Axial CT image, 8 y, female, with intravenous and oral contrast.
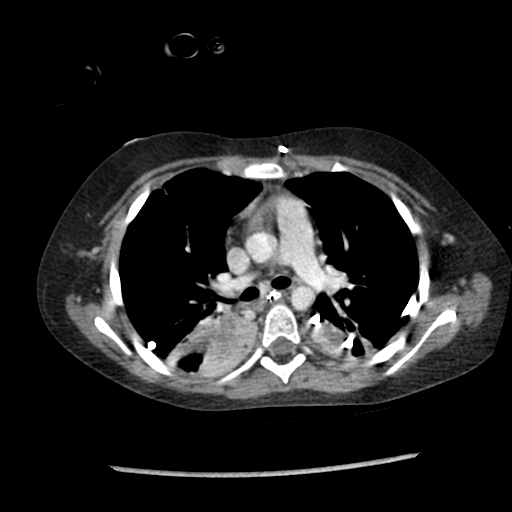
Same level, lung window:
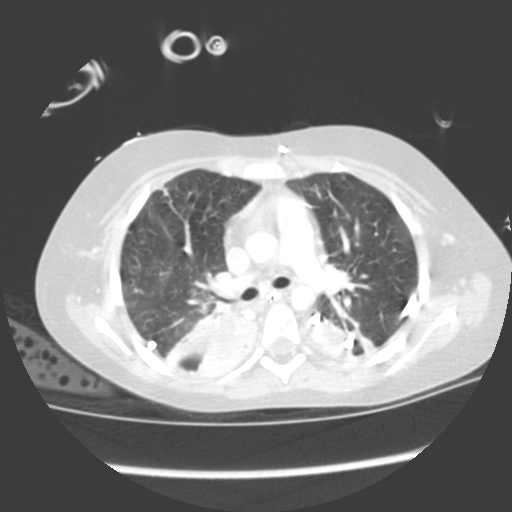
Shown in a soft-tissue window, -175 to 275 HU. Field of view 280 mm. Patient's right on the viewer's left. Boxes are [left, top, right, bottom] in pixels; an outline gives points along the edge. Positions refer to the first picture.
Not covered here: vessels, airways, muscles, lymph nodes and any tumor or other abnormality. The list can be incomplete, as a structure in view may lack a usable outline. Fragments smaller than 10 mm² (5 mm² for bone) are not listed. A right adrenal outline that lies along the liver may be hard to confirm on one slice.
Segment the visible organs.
| Structure | Location |
|---|---|
| Right lung | outline 196,168 250,180 259,184 260,189 232,215 225,227 226,270 214,275 208,272 205,282 195,282 199,288 211,292 204,301 195,298 187,301 198,304 202,316 162,356 156,343 152,339 146,340 128,315 120,278 120,254 130,223 150,195 155,190 162,190 166,196 168,191 164,186 167,182 with a hole 186,224 190,233 191,254 183,249; [181, 357, 199, 369] |
| Esophagus | [263, 289, 285, 306] |
| Spinal canal | [270, 336, 294, 357] |
| Left lung | outline 315,172 347,172 381,191 391,201 413,239 417,254 417,285 399,315 406,318 404,323 379,347 360,332 358,323 347,313 350,299 340,299 337,294 345,289 353,290 357,285 345,271 328,261 311,206 286,185 288,180 with a hole 342,231 350,243 347,251 343,249; outline 321,294 324,294 329,299 331,305 342,321 342,326 336,325 329,319 321,318 320,313 316,308 315,304 317,298; [345, 320, 352, 329]; [353, 341, 362, 355] |
| Skeleton | outline 97,317 100,317 108,325 130,352 128,354 111,337 97,328 94,323 94,320; [110, 262, 121, 303]; outline 146,189 148,195 141,207 131,220 124,223 124,220 128,214 130,207 136,199 146,191; outline 135,335 138,338 138,342 142,347 150,351 164,366 169,368 168,373 166,374 157,372 141,357 134,343; outline 258,348 261,349 261,353 251,365 233,377 224,379 229,374 244,365 252,357; [244, 163, 283, 177]; outline 298,354 302,354 305,358 290,373 286,382 284,382 278,375 261,363 261,359 263,357 268,357 279,366 285,365 292,361; [262, 305, 299, 346]; [332, 163, 345, 170]; outline 399,340 404,341 402,348 397,349 390,357 384,361 377,361 371,365 368,364 378,352 386,346; outline 446,309 452,309 455,312 455,321 446,322 444,324 436,326 408,359 393,372 387,373 391,367 402,359 418,344 430,326 438,316; outline 393,195 407,208 412,219 419,227 420,231 413,232 411,230 398,211 393,200; [418, 265, 429, 302] |
| Outer skin contour | outline 320,127 373,130 417,151 461,194 510,254 510,298 493,348 478,366 446,383 374,405 198,411 162,403 119,385 81,362 52,335 38,305 40,261 50,235 73,195 113,152 137,138 164,132 194,131 231,137 259,137 |